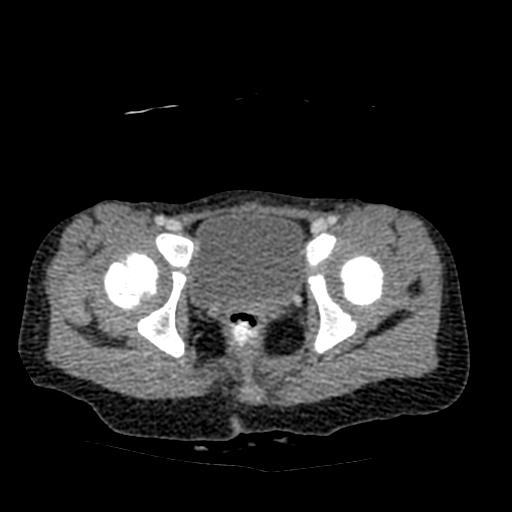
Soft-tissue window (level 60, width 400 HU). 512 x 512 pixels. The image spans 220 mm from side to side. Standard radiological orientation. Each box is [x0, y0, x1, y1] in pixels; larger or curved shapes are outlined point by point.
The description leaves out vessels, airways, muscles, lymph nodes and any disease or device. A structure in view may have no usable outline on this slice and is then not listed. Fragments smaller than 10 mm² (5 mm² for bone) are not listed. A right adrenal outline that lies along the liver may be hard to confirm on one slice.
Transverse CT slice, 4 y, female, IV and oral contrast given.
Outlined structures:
- Bladder: outline 224,215 275,216 300,227 301,278 292,301 243,301 217,309 192,303 190,271 200,226 209,218; area 17.3 cm²
- Rectum: [222, 308, 267, 363]; area 3.8 cm²
- Head of the right femur: [103, 254, 157, 306]; area 4.2 cm²
- Head of the left femur: [342, 256, 383, 304]; area 3.0 cm²
- Remaining bones: outline 175,271 180,272 185,276 185,281 180,290 174,312 175,329 183,343 183,353 178,357 160,349 143,336 138,331 137,326 141,319 158,310 167,302 173,289 172,272; [156, 234, 193, 267]; [307, 233, 335, 265]; outline 318,274 323,277 328,296 343,312 349,315 356,325 355,330 351,335 322,352 317,351 314,345 320,329 321,318 318,304 308,281 310,276
- Body surface (skin): outline 231,190 364,200 414,212 431,223 452,254 461,289 469,369 459,395 434,412 362,423 326,435 200,447 118,433 86,405 45,387 31,375 19,345 26,285 34,255 56,225 105,201 180,202